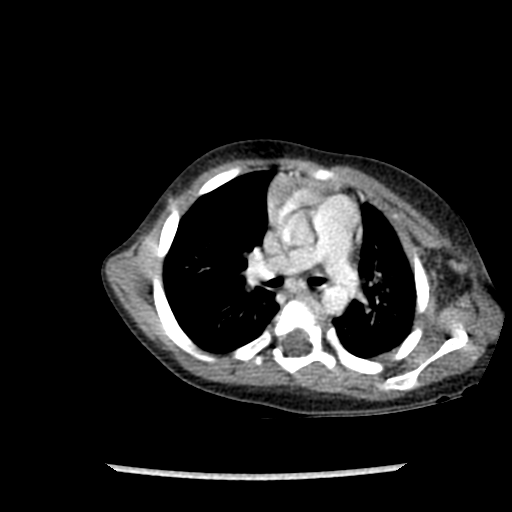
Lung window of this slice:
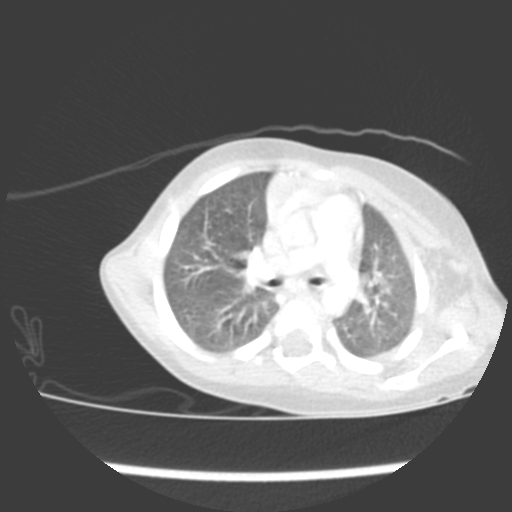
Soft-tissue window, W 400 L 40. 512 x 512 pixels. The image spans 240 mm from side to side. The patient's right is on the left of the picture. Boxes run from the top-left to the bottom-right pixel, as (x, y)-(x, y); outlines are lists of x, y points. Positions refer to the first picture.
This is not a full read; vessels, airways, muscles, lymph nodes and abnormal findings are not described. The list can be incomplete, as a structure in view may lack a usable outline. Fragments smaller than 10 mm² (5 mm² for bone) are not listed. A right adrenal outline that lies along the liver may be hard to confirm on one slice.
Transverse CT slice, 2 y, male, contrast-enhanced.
On this slice:
- Right lung: outline (252, 172) (272, 174) (265, 189) (267, 221) (261, 240) (238, 255) (245, 261) (245, 267) (236, 275) (243, 280) (242, 294) (262, 288) (271, 294) (277, 310) (256, 337) (227, 351) (210, 351) (196, 343) (178, 322) (166, 294) (164, 264) (180, 221) (196, 201)
- Thymus: outline (279, 173) (307, 178) (311, 182) (309, 184) (294, 187) (285, 193) (275, 205) (271, 205) (268, 200) (268, 189) (274, 177)
- Heart: outline (311, 188) (339, 190) (349, 195) (361, 215) (362, 239) (357, 251) (338, 265) (320, 273) (299, 275) (285, 269) (274, 255) (271, 227) (283, 202)
- Spinal canal: (284, 331)-(308, 356)
- Esophagus: (284, 278)-(304, 291)
- Left lung: outline (365, 204) (379, 212) (391, 227) (411, 273) (414, 298) (409, 330) (402, 339) (389, 349) (362, 357) (344, 346) (334, 322) (355, 301) (362, 306) (371, 329) (376, 322) (382, 323) (376, 317) (378, 307) (388, 306) (381, 296) (389, 294) (392, 285) (378, 269) (379, 260) (376, 258) (373, 261) (369, 275) (359, 271) (364, 243) (362, 207); (369, 286)-(379, 294)
- Skeleton: outline (173, 209) (178, 216) (177, 227) (169, 247) (165, 253) (160, 256) (154, 252) (153, 244) (156, 247) (159, 245) (162, 228) (166, 220) (172, 215); outline (156, 279) (159, 281) (160, 287) (175, 321) (189, 341) (186, 342) (185, 345) (193, 352) (192, 353) (173, 342) (165, 333) (162, 327) (154, 300) (154, 280); (195, 354)-(212, 361); (200, 169)-(237, 193); (237, 332)-(269, 360); (256, 357)-(260, 363); outline (293, 300) (303, 303) (313, 315) (314, 325) (318, 326) (320, 329) (320, 350) (333, 358) (335, 363) (332, 368) (329, 368) (319, 360) (314, 360) (295, 371) (290, 372) (275, 359) (273, 352) (275, 349) (278, 349) (284, 358) (305, 357) (315, 350) (313, 344) (309, 340) (309, 334) (302, 327) (295, 327) (280, 335) (275, 332) (278, 323) (277, 317) (281, 315) (284, 307); (314, 171)-(333, 178); outline (332, 328) (335, 330) (334, 333) (338, 342) (346, 352) (355, 357) (379, 364) (381, 367) (380, 370) (375, 373) (362, 373) (352, 370) (342, 363) (338, 349) (327, 336) (328, 331); outline (459, 325) (461, 325) (461, 329) (465, 332) (467, 336) (465, 345) (460, 348) (444, 353) (427, 363) (418, 373) (415, 379) (415, 383) (411, 387) (405, 389) (398, 389) (390, 387) (386, 388) (384, 386) (387, 380) (390, 378) (402, 376) (417, 369) (421, 364) (437, 352) (446, 341) (455, 336) (454, 335) (456, 333) (456, 329) (458, 330) (460, 328); (396, 330)-(420, 358); (415, 260)-(428, 311)
- Outer skin contour: outline (251, 139) (283, 140) (385, 162) (422, 181) (456, 211) (503, 305) (493, 349) (472, 385) (449, 399) (405, 411) (346, 417) (305, 416) (229, 399) (195, 387) (170, 371) (137, 339) (106, 292) (102, 277) (106, 259) (191, 163) (225, 144)